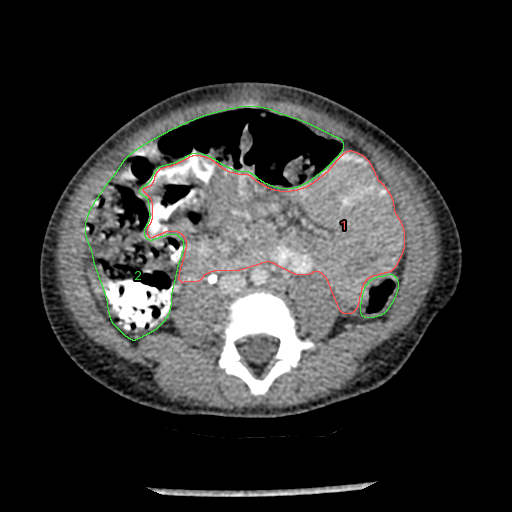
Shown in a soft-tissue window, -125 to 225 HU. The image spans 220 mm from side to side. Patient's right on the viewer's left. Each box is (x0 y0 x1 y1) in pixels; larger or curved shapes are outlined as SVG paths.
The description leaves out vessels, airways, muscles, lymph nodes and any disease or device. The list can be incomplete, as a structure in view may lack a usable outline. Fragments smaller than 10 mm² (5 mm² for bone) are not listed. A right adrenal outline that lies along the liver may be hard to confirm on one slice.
CT, axial slice, girl aged 3, with intravenous and oral contrast.
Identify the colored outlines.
1: small bowel
2: large bowel
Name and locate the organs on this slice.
- Liver: (88 271 103 302)
- Small bowel: outline M349 150L369 161L377 178L391 195L395 213L404 230V248L396 266L365 281L357 308L351 313L339 310L329 284L320 272L295 274L268 261L239 270H215L198 281L181 282L178 276L186 247L184 237L176 231H166L153 237L147 234L152 203L142 189L152 183L160 168L200 155L230 172L248 174L269 188L289 191L312 183Z; area 46.4 cm²
- Large bowel: outline M239 106L269 108L307 122L340 138L343 149L323 171L293 188L274 187L247 171H236L201 153H192L157 168L151 180L139 190L149 204L150 218L144 234L150 240L176 234L184 246L167 317L153 331L132 340L110 319L85 235L88 212L123 160L134 150L185 122Z; (360 274 398 317); area 41.7 cm²
- Bone: outline M262 292L283 302L293 320L297 339L301 342H310L312 345L301 349L295 366H291L288 371L274 378L266 391L254 394L241 378L227 373L219 362L226 344V329L232 321L231 306L240 298Z with a hole M261 332L280 339L276 355L279 360L263 380H257L239 361L233 342L244 335Z
- Body surface (skin): outline M234 82L274 83L308 90L372 122L400 144L431 178L451 212L459 235L461 267L455 291L397 373L371 391L291 416L176 415L126 399L90 377L70 358L50 326L42 300L40 258L48 222L65 187L86 159L121 126L154 104L199 86Z